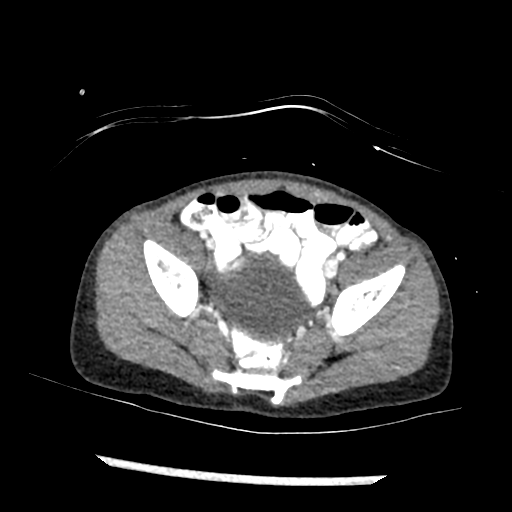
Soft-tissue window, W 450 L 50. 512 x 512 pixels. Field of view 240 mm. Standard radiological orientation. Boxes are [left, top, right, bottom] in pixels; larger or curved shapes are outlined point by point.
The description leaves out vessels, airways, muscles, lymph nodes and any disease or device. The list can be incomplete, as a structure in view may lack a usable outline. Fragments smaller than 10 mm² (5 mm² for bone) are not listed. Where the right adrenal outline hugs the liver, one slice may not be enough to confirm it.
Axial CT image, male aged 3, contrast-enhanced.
Outlined structures:
Small intestine: outline 279,189 312,201 355,206 366,215 378,233 378,242 370,249 341,248 328,256 323,265 326,290 318,305 309,298 294,270 273,252 261,254 245,249 218,209 216,201 221,192 251,194
Large intestine: outline 209,190 215,194 214,204 221,220 233,231 235,238 243,249 239,255 242,262 234,269 226,271 217,269 213,261 215,246 213,236 206,229 198,231 190,229 180,220 182,208 197,195; outline 230,329 258,342 285,342 285,346 277,368 274,370 258,370 242,367 238,363 232,349 229,332
Urinary bladder: outline 246,251 259,255 273,254 291,268 315,307 316,319 310,328 287,339 261,341 239,332 221,319 208,294 208,273 212,268 220,273 236,270 244,262 241,254
Bones: outline 146,240 151,240 160,245 185,262 194,272 197,278 198,298 194,308 188,315 180,316 173,312 156,291 149,276 143,252 143,245; outline 215,369 226,373 234,373 240,370 242,373 249,374 271,374 274,371 276,376 282,380 290,379 298,375 300,376 301,381 298,384 290,386 285,391 282,400 276,404 271,400 275,393 272,389 266,390 237,387 236,391 234,392 230,384 213,377 212,373; outline 399,264 404,267 404,274 393,295 376,314 355,331 347,335 341,335 334,327 331,317 336,300 346,290 364,284
Skin surface: outline 250,171 294,173 333,184 379,208 425,243 443,277 452,313 451,371 440,392 406,405 327,418 291,420 185,407 105,389 80,375 70,354 70,328 84,266 103,232 122,214 142,203 193,184